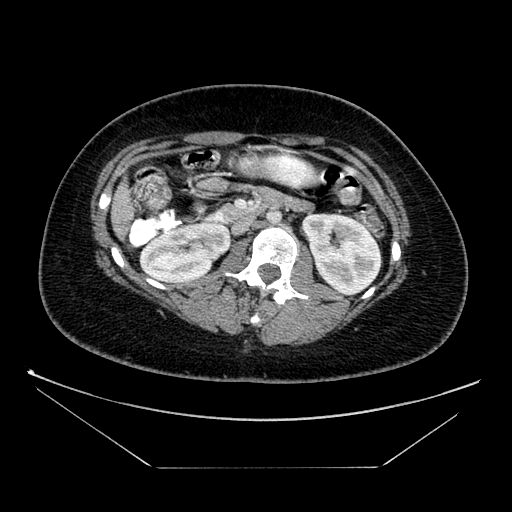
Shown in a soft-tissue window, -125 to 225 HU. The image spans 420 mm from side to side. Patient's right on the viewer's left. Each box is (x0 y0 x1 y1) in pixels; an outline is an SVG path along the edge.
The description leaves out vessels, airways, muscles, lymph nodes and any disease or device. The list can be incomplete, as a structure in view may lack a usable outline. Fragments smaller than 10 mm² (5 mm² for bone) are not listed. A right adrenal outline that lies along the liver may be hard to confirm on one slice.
Axial CT, girl aged 13, with intravenous and oral contrast.
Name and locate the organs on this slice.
[{"structure": "liver", "location": ["(111 176 134 239)"]},
{"structure": "large intestine", "location": ["outline M149 164L160 166L163 169L172 193L168 204L175 210L181 223L158 233L140 246L134 247L129 239V231L139 213L132 192L131 180L135 171Z", "(180 149 220 171)", "(322 164 362 206)", "outline M364 203L370 204L376 210L377 214L383 222L385 228V235L380 239L375 237L372 232L355 215L357 209Z"]},
{"structure": "right kidney", "location": ["outline M194 224H216L226 227L229 232L228 248L213 260L207 272L195 279L181 282L162 281L148 275L140 264L142 250L161 233Z"]},
{"structure": "small intestine", "location": ["(190 200 206 215)", "outline M208 177H220L233 183L265 186L311 202L314 204V209L311 212H298L284 208L267 207L254 195L244 191H234L221 195H215L199 190L196 187V183L199 180Z"]},
{"structure": "duodenum", "location": ["(204 210 227 224)"]},
{"structure": "pancreas", "location": ["outline M225 203H229L240 209H251L254 213L242 215L231 221L222 207Z"]},
{"structure": "stomach", "location": ["(242 152 318 189)"]},
{"structure": "spinal canal", "location": ["(258 265 274 280)"]},
{"structure": "left kidney", "location": ["outline M313 214L346 216L361 224L372 236L380 252V267L366 287L352 294H345L334 288L320 274L310 241L302 228L304 219Z"]},
{"structure": "skeleton", "location": ["(99 194 110 208)", "(112 248 123 266)", "(147 279 163 288)", "outline M271 227L284 230L296 243L297 255L290 271V285L299 294L307 296L306 299L300 297L286 298L283 303L279 304L275 300L274 295L278 290L268 287L281 276L280 267L275 263L268 261L260 264L257 268L258 275L265 285L263 288L260 285L251 286L245 279L241 280L235 275L250 262L254 239L263 230Z", "(251 316 258 322)", "(363 288 374 297)", "(392 242 400 259)"]},
{"structure": "outer skin contour", "location": ["outline M214 84H276L342 98L377 117L412 152L451 210L467 257V293L461 314L448 338L436 350L406 367L357 379L306 385L209 383L154 375L113 363L81 348L56 328L40 296L38 262L48 213L67 169L102 127L127 110L165 94Z"]}]